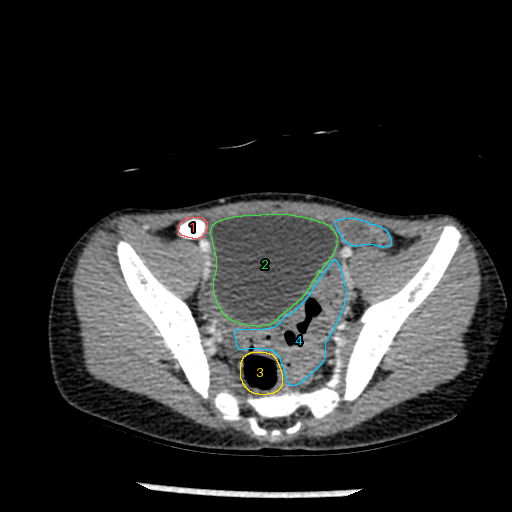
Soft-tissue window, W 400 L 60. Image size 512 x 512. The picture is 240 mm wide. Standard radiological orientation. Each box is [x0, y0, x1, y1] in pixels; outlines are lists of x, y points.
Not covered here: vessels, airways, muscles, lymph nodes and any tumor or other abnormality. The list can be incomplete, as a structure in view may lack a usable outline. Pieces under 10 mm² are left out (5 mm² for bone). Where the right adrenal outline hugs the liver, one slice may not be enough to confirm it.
Axial CT, 7-year-old girl, with intravenous and oral contrast.
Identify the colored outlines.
1: small intestine
2: urinary bladder
3: rectum
4: large intestine
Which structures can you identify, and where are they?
Small intestine at [178, 217, 207, 238]. Large intestine at outline 334,259 341,268 345,285 343,308 325,343 322,363 300,383 290,385 276,353 261,348 238,349 234,331 275,326 307,297; [335, 218, 391, 247]. Urinary bladder: outline 260,214 289,214 323,222 334,230 337,244 305,294 274,322 256,326 227,318 217,304 213,292 216,257 210,229 212,224 225,218. Rectum at [240, 352, 282, 394]. The bones are at outline 120,242 127,243 151,274 187,306 208,365 207,397 192,386 163,337 156,334 159,332 157,326 127,286 117,253; [215, 392, 238, 419]; outline 323,388 333,390 339,398 331,411 319,418 314,415 307,404 298,405 294,410 286,415 266,416 257,411 248,401 250,399 281,396 284,394 310,394; [249, 418, 265, 435]; [286, 422, 302, 436]; outline 446,226 455,228 460,237 442,276 401,324 360,393 351,400 345,399 348,364 364,325 361,320 363,315 372,305 395,295 419,271. Skin surface at outline 253,192 312,194 392,214 444,214 461,221 474,233 495,266 505,292 506,307 487,363 473,389 451,418 409,437 356,449 333,452 224,451 148,437 88,415 64,399 50,367 48,315 58,272 79,238 100,219 118,210 175,208.